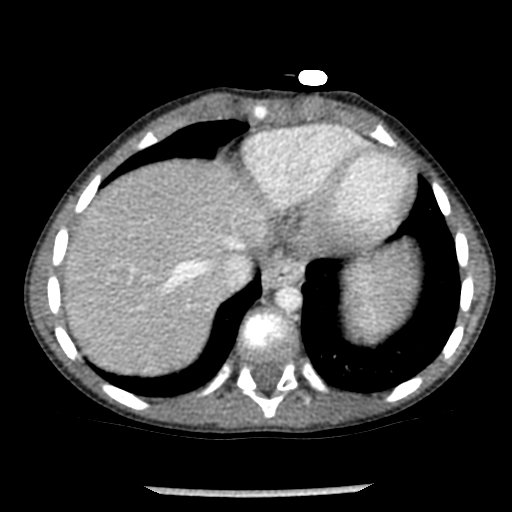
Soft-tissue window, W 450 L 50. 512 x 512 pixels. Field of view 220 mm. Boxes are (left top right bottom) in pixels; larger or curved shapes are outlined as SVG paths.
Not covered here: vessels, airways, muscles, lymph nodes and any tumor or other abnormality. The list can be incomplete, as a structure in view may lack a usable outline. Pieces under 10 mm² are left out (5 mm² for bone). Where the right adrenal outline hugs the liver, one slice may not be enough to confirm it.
Axial CT, male aged 5, IV and oral contrast given.
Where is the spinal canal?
At (255 365 279 390).
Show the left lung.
Outline M420 179L430 187L455 249L460 289L453 327L438 354L411 377L377 391L343 389L327 381L306 352L301 334L302 288L310 271L335 287L338 326L343 337L354 346L374 349L400 330L414 314L425 279V260L418 242L400 231L416 199Z.
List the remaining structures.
Liver: outline M174 160L214 162L232 169L261 204L268 221L267 234L253 259L250 278L217 305L207 337L191 362L159 375L111 371L84 354L66 318L65 280L72 240L85 211L103 189L132 171Z; outline M404 241L412 248L418 268L417 290L408 313L397 326L376 341L362 343L352 339L345 320V277L348 270L365 256Z
Right lung: outline M254 276L259 278L261 294L246 314L231 354L215 376L203 386L176 397L149 398L122 389L103 376V371L152 375L185 365L204 344L219 304Z; outline M224 118H236L243 121L247 125V130L238 139L223 147L212 159L165 161L112 177L116 169L127 158L153 144L172 130L192 122Z
Heart: outline M316 122H335L345 126L370 142L402 155L415 171L409 205L393 232L373 245L344 255L330 256L303 245L300 242L303 221L297 210L266 199L251 186L242 169V148L248 138Z
Esophagus: outline M274 259H284L295 264L299 271L298 278L294 282L285 285L276 287L266 286L262 281L261 269L265 263Z
Skeleton: (47 276 60 313); (53 229 67 265); (55 327 76 359); (75 175 100 212); (103 385 147 409); (138 132 156 147); outline M225 366H227L229 369L227 376L215 389L204 394L203 392L210 386L220 373L224 371L223 368Z; outline M245 367L249 370V374L255 384L253 391L258 397L270 400L272 398L282 396L272 416H265L261 406L249 395L244 393V391L237 384L240 374Z; outline M265 313L274 314L281 318V324L284 327V331L282 332L283 336L281 338L275 337L262 348L257 346L253 348L250 346L249 347L245 343V338L243 335L246 323L251 317L257 314L262 315Z; (255 106 265 117); (277 364 296 390); (303 364 324 390); (371 125 394 145); (387 378 421 401); (433 183 450 215); (443 326 463 358); (455 232 468 266); (460 277 473 310)
Outer skin contour: outline M211 88L275 89L301 94H329L337 88L361 96L402 123L458 189L487 240L494 265V290L487 316L470 351L451 375L425 397L388 417L327 431L198 433L149 425L119 415L78 389L48 358L26 314L24 285L32 252L55 206L82 170L132 123L162 104Z